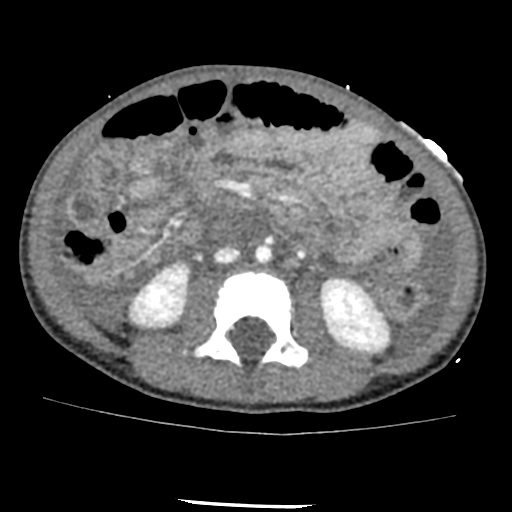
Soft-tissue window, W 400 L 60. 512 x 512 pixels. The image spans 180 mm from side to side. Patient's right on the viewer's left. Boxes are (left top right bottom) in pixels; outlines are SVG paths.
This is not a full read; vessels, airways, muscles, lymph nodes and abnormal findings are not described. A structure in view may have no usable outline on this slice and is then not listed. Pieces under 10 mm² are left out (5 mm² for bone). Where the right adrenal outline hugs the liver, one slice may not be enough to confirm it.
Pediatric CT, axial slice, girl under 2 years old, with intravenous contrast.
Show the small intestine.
Outline M222 76L261 77L294 84L361 116L408 150L435 186L445 207L439 235L412 273L392 281L375 294L350 265L312 253L287 231L277 227L223 237L150 272L146 265L152 252L186 223L188 212L184 208L160 219L150 207L117 206L106 210L92 225L73 226L69 223L66 202L72 180L95 134L114 111L156 92Z.
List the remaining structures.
Large intestine: outline M115 209L152 211L157 219V235L145 250L121 263L105 281H87L69 271L63 264L60 236L68 228L94 226L107 212Z; (382 280 428 323)
Right kidney: outline M179 261H185L189 266V284L182 316L174 324L161 329L149 330L136 326L129 317L132 298L156 272Z
Left kidney: outline M334 277L346 278L360 284L385 316L389 328V342L381 353H362L340 345L331 338L322 314L320 288L324 281Z
Skeleton: outline M247 272L264 274L285 286L290 301V335L307 351V359L300 366L262 361L276 341V334L264 319L256 315L240 317L224 334L235 350L239 364L228 359L196 354L197 348L210 338L216 328L214 308L218 305L220 290L229 278Z
Outer skin contour: outline M223 66L293 72L345 88L426 137L449 159L477 215L484 242L486 270L483 294L473 324L457 352L437 372L390 397L348 411L265 415L224 412L172 403L132 389L65 349L39 322L22 283L19 237L30 189L48 155L78 124L153 80L183 70Z